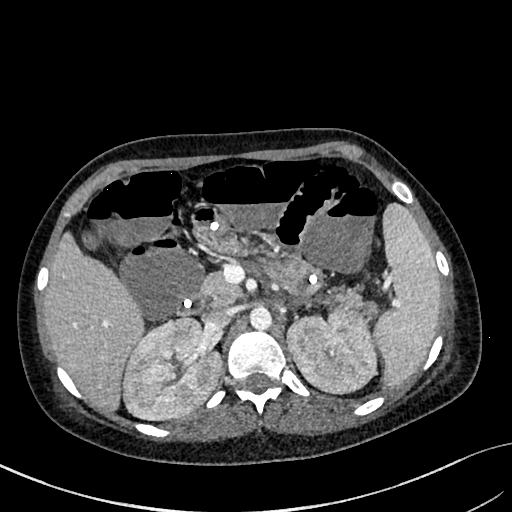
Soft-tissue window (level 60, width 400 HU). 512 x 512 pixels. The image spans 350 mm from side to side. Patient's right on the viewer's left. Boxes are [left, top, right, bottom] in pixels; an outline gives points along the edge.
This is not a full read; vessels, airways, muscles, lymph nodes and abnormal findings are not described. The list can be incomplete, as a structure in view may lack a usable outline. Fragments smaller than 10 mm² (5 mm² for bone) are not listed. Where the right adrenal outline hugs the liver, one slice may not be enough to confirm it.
Axial CT, female aged 15, contrast given.
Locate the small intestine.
Outline 204,206 212,206 219,211 223,221 234,230 236,237 245,247 247,255 237,256 217,251 201,244 194,238 191,231 192,212; outline 340,166 351,170 359,179 360,185 347,190 321,208 305,225 299,240 299,250 307,262 322,270 323,282 316,294 294,295 272,280 262,268 266,262 286,255 286,250 274,239 273,228 286,206 308,181 319,174 330,184 340,176.
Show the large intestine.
Outline 158,169 174,169 182,177 183,191 176,201 180,216 176,234 179,244 205,272 199,289 179,298 173,317 149,320 142,315 118,272 118,262 129,248 112,244 91,251 81,241 81,230 86,225 84,214 87,205 104,185 119,178 127,180 134,172; outline 304,159 335,166 339,169 339,175 329,183 321,174 313,175 288,201 271,228 232,227 217,207 200,197 202,177 214,170 235,164 262,165 268,161; outline 359,187 372,188 378,200 371,235 369,266 360,273 352,274 311,263 301,250 302,237 309,222 321,210 350,190.
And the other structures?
Liver: outline 66,232 72,235 84,256 99,261 116,274 143,321 145,330 127,358 115,411 100,407 76,387 62,369 50,340 46,315 47,283 56,251
Right kidney: outline 181,318 196,320 201,332 188,356 170,360 171,380 177,381 192,364 217,351 222,361 219,381 207,398 183,417 168,420 136,417 128,412 123,398 128,359 152,329
Duodenum: [176, 292, 205, 316]
Pancreas: [201, 271, 242, 306]; outline 346,289 353,289 364,297 373,300 377,305 377,316 369,322 366,322 364,316 359,309 354,307 338,306 334,299 334,295
Spinal canal: [242, 372, 272, 392]
Left kidney: outline 344,308 356,310 365,322 375,350 376,367 372,377 359,389 333,394 316,388 304,377 290,354 287,333 301,318 317,316 326,321 331,312
Spleen: outline 392,202 402,205 413,215 429,245 440,278 440,308 435,335 422,364 402,381 385,387 382,384 382,359 372,331 379,317 398,303 385,253 383,225 384,210
Bones: [37, 268, 48, 289]; outline 58,368 60,368 68,376 79,393 79,397 68,390 62,383 58,376; [136, 424, 167, 436]; [207, 391, 224, 408]; [228, 331, 284, 378]; outline 278,387 281,389 277,396 275,398 268,398 264,402 261,412 257,410 256,405 250,399 243,400 236,392 237,390 243,390 250,391 254,394 260,395 269,388; outline 286,370 290,371 299,380 308,391 308,395 305,396 296,393 282,381 282,376; outline 376,398 382,398 383,401 374,410 362,415 355,413 357,408 366,402; outline 396,182 403,184 409,190 412,198 410,202 408,203 402,200 394,192 392,186; outline 438,337 441,338 441,347 435,359 429,366 424,368 433,343; [436, 252, 448, 274]
Skin surface: outline 284,128 339,128 366,136 394,156 439,204 461,242 479,300 481,355 468,387 442,408 366,443 310,459 253,465 190,466 134,459 97,447 56,424 39,405 26,378 18,343 16,308 26,252 58,193 92,159 127,142 172,134 221,134